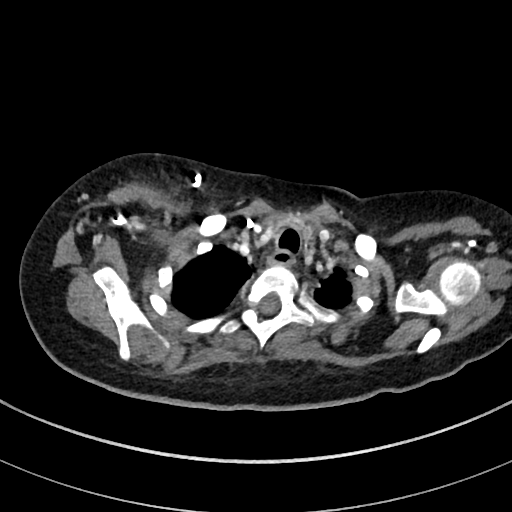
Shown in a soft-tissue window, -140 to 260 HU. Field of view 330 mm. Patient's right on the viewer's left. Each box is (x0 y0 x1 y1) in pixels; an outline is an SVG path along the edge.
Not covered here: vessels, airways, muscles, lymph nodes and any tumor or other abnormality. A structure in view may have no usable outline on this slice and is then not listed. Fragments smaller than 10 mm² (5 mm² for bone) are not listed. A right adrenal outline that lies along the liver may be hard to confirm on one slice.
CT, axial slice, boy, 13 years old, with contrast.
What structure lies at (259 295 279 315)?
Vertebral canal.
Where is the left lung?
At (314 268 351 308); area 4.6 cm².
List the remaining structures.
Right lung: outline M218 246L243 259L251 273L220 311L205 317H192L174 304L172 299L174 278L192 261Z; area 15.6 cm²
Esophagus: (266 250 295 266); area 1.6 cm²
Bone: outline M105 267L112 269L124 283L130 299L150 325L149 327L141 323H131L127 327L125 331L127 346L129 349V356L127 358H124L120 354V338L116 323L110 315L105 294L93 277L97 271Z; (150 294 166 315); (158 267 172 287); (188 319 220 332); (197 242 211 253); (199 215 225 235); outline M280 266L293 275L297 284V287L293 285L291 287L293 294L291 300L293 304L302 312L310 315L313 321L310 322L306 319L290 321L275 330L263 345H261L259 338L243 320L242 315L245 311L252 310L256 315V321L261 323L266 320H271L279 314L282 304L280 296L276 291H269L257 302L251 301L248 297L253 284L267 269Z; outline M301 298H303L305 301L311 304L321 314L326 316L330 314H335V319L332 321H325L317 318L300 301Z; (355 234 376 260); (355 265 368 277); (357 296 372 312); (395 284 445 314); outline M433 328H437L440 332L438 339L426 350L421 352L418 351V347L424 336L428 331Z; (440 263 479 303)
Body surface (skin): outline M138 152L174 154L234 170L334 186L362 196L420 189L456 190L510 210V341L455 374L411 391L378 395L347 405L298 411H209L159 405L116 395L73 376L46 353L28 323L19 287L22 255L46 210L69 186L109 160Z